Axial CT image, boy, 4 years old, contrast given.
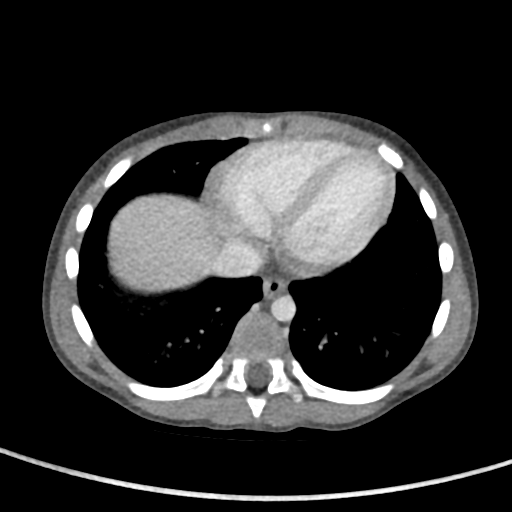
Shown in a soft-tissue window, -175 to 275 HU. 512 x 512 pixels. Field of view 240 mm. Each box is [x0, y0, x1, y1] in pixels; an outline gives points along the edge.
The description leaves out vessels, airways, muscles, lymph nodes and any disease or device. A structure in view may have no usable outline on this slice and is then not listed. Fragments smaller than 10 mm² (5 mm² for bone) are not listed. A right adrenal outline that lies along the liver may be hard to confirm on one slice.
On this slice:
Right lung: outline 234,138 243,138 245,142 209,168 199,192 158,190 140,193 121,205 107,226 103,255 109,289 127,312 142,316 161,309 211,278 257,277 261,280 261,297 238,319 224,349 203,374 178,385 144,383 110,359 82,310 78,274 84,236 105,194 143,159 176,144; 40.4 cm²
Liver: outline 148,195 177,196 208,211 222,246 210,271 201,279 168,289 143,291 125,284 112,271 109,260 112,222 126,205; 19.4 cm²
Heart: outline 296,138 332,139 370,150 388,165 393,180 389,210 362,249 338,265 312,275 279,274 250,265 224,240 211,209 212,181 218,167 227,158 257,142; 44.2 cm²
Spinal canal: [247, 364, 270, 386]
Esophagus: [263, 277, 283, 297]
Left lung: outline 398,175 411,187 431,224 441,273 437,310 421,346 395,374 362,389 325,385 304,370 290,347 290,327 298,310 290,285 325,278 350,264 365,250 388,223 394,208 with a hole 325,332 329,343 320,352 317,343; 41.2 cm²
Bones: [65, 248, 78, 278]; [72, 305, 92, 345]; [76, 204, 92, 231]; [104, 159, 130, 186]; outline 219,359 222,360 222,371 210,387 203,393 178,400 151,400 138,395 129,386 129,384 131,383 136,383 156,388 174,388 188,384 206,374; [226, 358, 246, 391]; [247, 397, 265, 417]; [263, 123, 270, 131]; [268, 359, 290, 393]; outline 292,361 295,361 310,379 322,386 335,390 356,392 371,390 387,385 390,385 391,388 385,395 379,399 363,404 346,404 330,401 309,395 307,393 299,379 292,371; [378, 144, 402, 167]; [420, 189, 436, 218]; [433, 300, 449, 336]; [439, 243, 453, 272]
Skin surface: outline 290,110 345,113 381,124 408,142 439,179 463,226 477,282 476,326 471,343 459,363 430,387 362,425 335,431 304,429 282,433 218,431 157,423 136,415 75,377 60,361 48,339 43,319 42,288 54,229 66,201 85,172 122,139 167,120 217,111